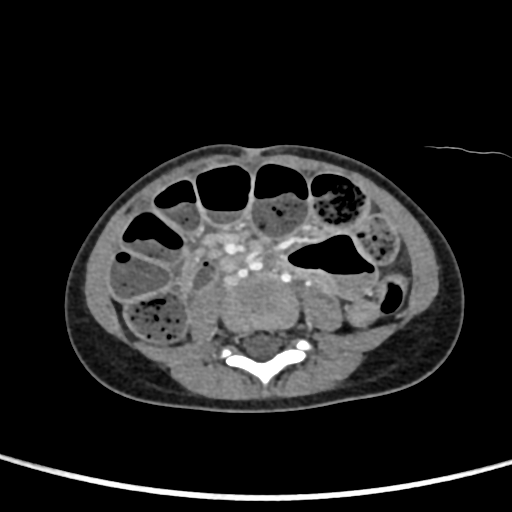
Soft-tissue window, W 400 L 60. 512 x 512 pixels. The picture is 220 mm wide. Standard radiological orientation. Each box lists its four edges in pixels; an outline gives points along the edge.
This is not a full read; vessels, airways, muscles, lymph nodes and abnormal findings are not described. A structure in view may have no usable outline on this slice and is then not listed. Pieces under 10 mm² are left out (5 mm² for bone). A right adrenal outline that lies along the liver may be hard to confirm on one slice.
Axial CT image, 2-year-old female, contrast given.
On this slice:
Large bowel: outline (254, 162) (274, 162) (308, 172) (333, 172) (357, 182) (371, 200) (370, 211) (385, 214) (395, 226) (399, 237) (395, 258) (386, 265) (375, 264) (358, 249) (350, 234) (313, 220) (293, 236) (279, 240) (260, 236) (247, 219) (229, 227) (208, 222) (187, 240) (172, 270) (173, 287) (187, 304) (189, 322) (186, 332) (168, 344) (152, 343) (137, 337) (124, 319) (123, 305) (110, 295) (107, 286) (114, 250) (128, 223) (156, 192) (174, 180) (212, 166); outline (205, 259) (212, 260) (217, 264) (219, 268) (219, 279) (215, 284) (209, 288) (194, 294) (190, 289) (190, 278) (196, 267); outline (395, 273) (400, 274) (407, 279) (407, 292) (402, 306) (396, 312) (382, 315) (367, 325) (352, 325) (348, 320) (348, 309) (350, 305) (360, 299) (372, 302) (375, 298) (375, 290) (379, 280) (383, 276). Small bowel at outline (244, 229) (250, 229) (258, 237) (263, 240) (272, 241) (274, 245) (267, 250) (252, 251) (239, 268) (226, 274) (222, 272) (220, 264) (216, 260) (208, 257) (201, 258) (189, 275) (187, 286) (190, 294) (189, 296) (185, 295) (180, 289) (180, 279) (184, 262) (187, 256) (199, 245) (202, 238) (211, 233) with a hole (238, 241) (244, 242) (248, 246) (247, 250) (240, 254) (229, 255) (225, 253) (221, 247) (224, 243); outline (340, 233) (346, 234) (358, 252) (377, 268) (375, 285) (364, 295) (355, 299) (341, 297) (312, 279) (296, 275) (282, 264) (283, 257) (290, 249) (319, 242). The bone is at outline (301, 340) (305, 341) (309, 345) (307, 349) (303, 350) (305, 356) (298, 362) (285, 365) (265, 383) (251, 372) (237, 366) (229, 365) (226, 362) (227, 357) (222, 355) (223, 351) (226, 349) (230, 352) (231, 355) (241, 355) (255, 362) (264, 363) (286, 350) (296, 350) (297, 344). Body surface (skin): outline (217, 145) (255, 148) (306, 146) (334, 152) (376, 170) (426, 213) (454, 255) (464, 294) (458, 337) (450, 353) (432, 373) (411, 386) (376, 397) (265, 413) (214, 412) (145, 403) (116, 393) (92, 376) (72, 346) (65, 320) (66, 285) (78, 250) (100, 216) (134, 182) (172, 158).